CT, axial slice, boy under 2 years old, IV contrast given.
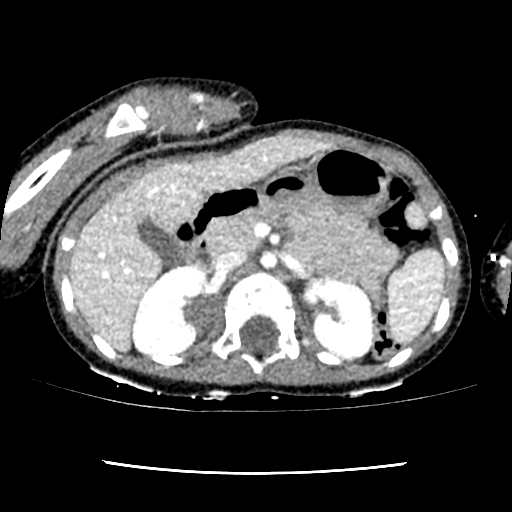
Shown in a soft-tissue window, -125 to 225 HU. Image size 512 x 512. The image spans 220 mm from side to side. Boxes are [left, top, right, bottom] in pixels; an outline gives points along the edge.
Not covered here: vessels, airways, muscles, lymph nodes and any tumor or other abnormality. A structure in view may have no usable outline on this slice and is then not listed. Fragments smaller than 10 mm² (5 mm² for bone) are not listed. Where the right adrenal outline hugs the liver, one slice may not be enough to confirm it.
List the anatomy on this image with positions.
| Label | Position |
|---|---|
| Spinal canal | [240, 315, 279, 354] |
| Liver | outline 276,136 312,138 333,145 294,159 251,183 207,192 193,213 181,219 172,230 158,225 147,213 138,214 135,236 154,254 158,268 136,304 129,350 122,353 109,346 85,320 71,286 72,255 89,220 119,191 153,168 212,158 |
| Gallbladder | outline 140,214 147,214 158,227 171,232 178,239 183,251 183,264 162,272 155,253 137,236 136,225 138,216 |
| Spleen | outline 428,248 436,249 444,261 445,273 441,298 427,323 417,334 404,342 396,342 390,328 388,280 410,255; [405, 200, 427, 228] |
| Stomach | outline 335,146 361,151 386,167 386,187 370,211 362,215 336,213 306,195 279,204 261,199 259,183 264,178 291,162 |
| Pancreas | [206, 216, 259, 251] |
| Duodenum | outline 253,184 257,184 261,203 258,211 252,214 218,216 206,228 205,242 209,248 217,253 213,270 207,271 198,263 190,263 188,255 195,238 192,217 202,199 215,190 |
| Small intestine | outline 302,197 334,214 360,217 402,253 402,258 383,280 387,296 382,303 372,305 367,293 355,283 311,272 294,255 280,247 282,236 257,215 263,202 285,205 |
| Large intestine | [175, 219, 193, 243]; outline 392,175 402,177 413,190 415,198 404,209 405,220 413,230 422,230 431,225 435,241 430,247 405,252 364,221 362,217 373,211 381,201; outline 384,304 387,304 387,318 390,335 396,344 405,344 405,346 396,354 383,360 377,360 373,359 370,354 370,350 373,345 374,339 374,324 372,311 |
| Right kidney | outline 187,265 200,266 206,274 201,291 188,297 182,308 183,318 195,329 193,343 183,351 171,355 154,356 141,353 134,345 132,328 144,294 161,276 174,268 |
| Left kidney | outline 315,277 328,277 352,284 366,295 370,306 372,339 368,350 360,357 354,359 339,357 327,350 316,337 313,323 319,312 325,312 335,322 339,320 339,315 332,305 320,298 315,304 307,301 306,284 |
| Bones | outline 63,150 66,150 68,152 66,159 43,187 22,205 12,211 7,211 6,205 8,200 24,180 46,160; [62, 238, 73, 248]; [62, 280, 73, 309]; [95, 337, 114, 357]; [107, 104, 146, 136]; [155, 356, 179, 365]; outline 254,274 265,274 281,284 291,299 290,307 294,313 293,332 298,347 295,357 283,356 270,360 280,351 280,330 272,318 262,313 251,315 240,326 237,348 224,357 217,354 213,348 226,329 226,306 230,293 239,282; [245, 356, 261, 371]; [319, 352, 338, 363]; [390, 349, 410, 365]; [431, 208, 441, 217]; [435, 300, 449, 328]; [443, 239, 457, 263] |
| Skin surface | outline 156,76 227,80 246,88 262,113 273,120 327,122 401,146 425,167 445,193 475,250 484,250 499,236 510,232 511,282 507,299 510,303 497,311 480,305 472,307 449,342 424,367 390,389 353,399 240,395 227,389 196,399 180,399 158,395 143,383 101,375 64,340 39,294 33,291 1,291 0,229 4,208 1,203 20,159 39,136 103,94 130,82 |